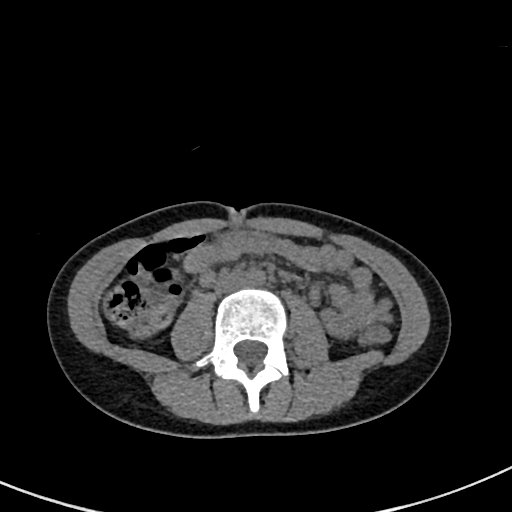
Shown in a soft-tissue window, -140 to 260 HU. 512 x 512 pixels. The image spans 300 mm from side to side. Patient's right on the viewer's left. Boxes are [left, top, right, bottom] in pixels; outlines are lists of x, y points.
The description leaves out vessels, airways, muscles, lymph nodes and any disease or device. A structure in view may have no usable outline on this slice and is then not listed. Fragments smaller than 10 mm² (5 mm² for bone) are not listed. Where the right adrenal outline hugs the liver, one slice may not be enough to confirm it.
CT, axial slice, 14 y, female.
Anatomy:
Large bowel: outline 232,228 267,232 276,237 223,236 185,253 178,263 185,295 165,330 136,340 104,317 101,307 104,289 123,263 142,246 161,239; [357, 324, 391, 347]
Small bowel: outline 236,236 290,240 316,248 328,243 338,250 347,250 353,255 357,267 364,267 370,272 374,301 382,297 391,300 389,312 393,322 371,323 350,339 334,339 326,332 319,314 328,307 326,297 322,292 320,306 314,307 309,298 309,285 312,281 333,282 354,291 354,284 346,277 310,271 276,254 244,253 236,261 213,266 211,269 217,277 207,288 197,284 196,273 184,271 183,260 187,254 221,238
Bone: outline 248,289 274,295 285,316 285,329 281,338 287,374 282,374 260,388 256,411 250,409 248,393 240,381 217,374 212,362 197,365 214,348 216,318 222,301 236,292 with a hole 246,338 257,339 268,346 263,361 265,367 251,380 236,366 237,358 233,352 234,344
Body surface (skin): outline 194,201 233,207 266,202 297,204 348,218 403,246 432,273 449,306 449,342 433,375 406,402 380,417 343,429 302,435 213,439 179,437 129,425 98,409 72,385 52,349 46,316 52,284 63,265 97,236 153,210